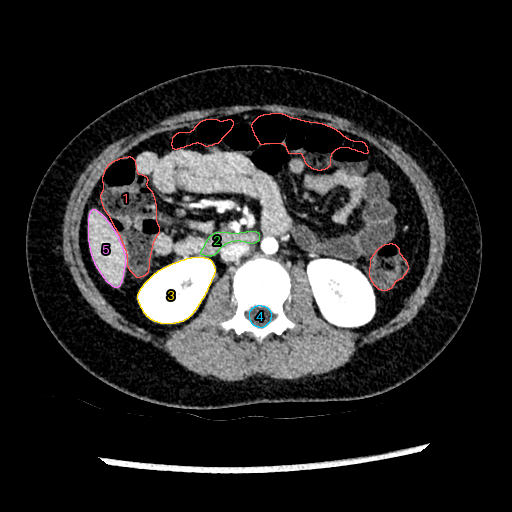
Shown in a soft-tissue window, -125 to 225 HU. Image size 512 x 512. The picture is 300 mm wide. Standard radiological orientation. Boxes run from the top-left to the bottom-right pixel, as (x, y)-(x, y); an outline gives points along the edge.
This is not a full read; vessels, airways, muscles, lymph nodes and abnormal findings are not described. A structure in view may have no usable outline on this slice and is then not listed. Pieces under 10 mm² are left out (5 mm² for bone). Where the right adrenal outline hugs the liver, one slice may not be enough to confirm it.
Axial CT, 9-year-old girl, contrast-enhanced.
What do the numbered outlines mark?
1: large intestine
2: duodenum
3: right kidney
4: spinal canal
5: liver
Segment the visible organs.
Spinal canal: outline (257, 305) (265, 306) (271, 312) (270, 321) (263, 327) (253, 325) (249, 319) (249, 311) (251, 308)
Liver: outline (92, 209) (101, 213) (110, 223) (123, 248) (125, 266) (123, 277) (118, 287) (112, 286) (105, 280) (96, 267) (91, 255) (88, 241) (88, 217); 6.8 cm²
Duodenum: outline (246, 231) (258, 232) (259, 240) (254, 243) (239, 240) (231, 241) (223, 245) (214, 255) (211, 256) (203, 255) (200, 253) (208, 237) (215, 232) (238, 233); 2.7 cm²
Small intestine: outline (237, 122) (247, 122) (260, 146) (280, 144) (284, 147) (285, 158) (277, 175) (283, 203) (291, 220) (306, 226) (320, 240) (345, 233) (353, 235) (361, 230) (365, 225) (361, 218) (365, 202) (361, 200) (347, 223) (340, 225) (331, 217) (348, 202) (349, 189) (340, 184) (321, 196) (303, 187) (304, 176) (333, 172) (332, 156) (340, 148) (364, 154) (368, 162) (367, 171) (380, 173) (388, 182) (390, 192) (387, 199) (397, 211) (393, 239) (378, 245) (367, 258) (346, 259) (309, 252) (300, 248) (287, 233) (277, 236) (262, 233) (262, 204) (256, 198) (241, 193) (195, 193) (182, 189) (167, 193) (154, 184) (149, 173) (142, 173) (138, 168) (137, 157) (143, 152) (153, 152) (161, 158) (177, 150) (208, 154) (207, 148) (211, 146) (227, 151) (222, 140); outline (161, 233) (166, 234) (173, 243) (187, 236) (198, 236) (202, 237) (204, 240) (199, 250) (194, 254) (179, 255) (170, 252) (166, 255) (158, 255) (154, 250) (154, 244); outline (159, 211) (173, 217) (188, 218) (198, 221) (213, 220) (213, 229) (209, 233) (204, 233) (197, 231) (184, 224) (162, 226) (160, 225) (158, 220); (288, 157)-(303, 173); 53.5 cm²
Large intestine: outline (128, 156) (135, 160) (137, 172) (148, 179) (146, 184) (155, 199) (156, 220) (159, 226) (151, 249) (148, 272) (140, 277) (136, 277) (129, 270) (120, 236) (104, 210) (100, 198) (103, 189) (102, 176) (107, 165); outline (205, 119) (217, 119) (220, 121) (231, 119) (233, 121) (233, 125) (218, 143) (205, 146) (197, 142) (177, 149) (172, 148) (172, 137) (176, 133) (189, 132) (200, 121); outline (270, 113) (282, 113) (293, 118) (325, 124) (351, 140) (364, 142) (368, 152) (363, 153) (348, 147) (340, 147) (331, 154) (330, 165) (327, 168) (313, 169) (305, 163) (300, 153) (288, 153) (282, 143) (259, 143) (251, 124) (258, 116); outline (389, 243) (395, 244) (399, 248) (399, 252) (407, 262) (408, 269) (403, 277) (397, 280) (391, 288) (387, 290) (381, 290) (373, 284) (369, 277) (370, 258) (379, 247); 35.8 cm²
Right kidney: outline (191, 257) (208, 258) (215, 268) (214, 275) (200, 303) (183, 321) (160, 323) (150, 319) (143, 312) (137, 299) (140, 288) (158, 270); 12.5 cm²
Left kidney: outline (324, 258) (339, 260) (353, 266) (369, 282) (375, 297) (375, 311) (367, 323) (356, 327) (340, 327) (323, 316) (316, 302) (306, 268) (311, 261); 12.3 cm²
Bones: outline (256, 258) (265, 258) (278, 263) (289, 278) (289, 293) (282, 304) (282, 311) (294, 325) (287, 327) (280, 334) (272, 331) (263, 337) (257, 336) (251, 331) (243, 331) (238, 334) (232, 327) (226, 329) (222, 325) (223, 322) (230, 320) (235, 315) (237, 309) (233, 287) (237, 270) with a hole (254, 304) (266, 305) (278, 316) (264, 328) (256, 328) (243, 314)
Skin surface: outline (240, 64) (308, 70) (376, 96) (407, 116) (432, 139) (458, 171) (471, 195) (481, 231) (481, 266) (469, 310) (452, 339) (422, 370) (385, 393) (354, 401) (260, 403) (206, 410) (158, 405) (128, 395) (86, 370) (54, 337) (36, 305) (26, 261) (28, 215) (42, 178) (60, 152) (99, 116) (144, 90) (192, 72)